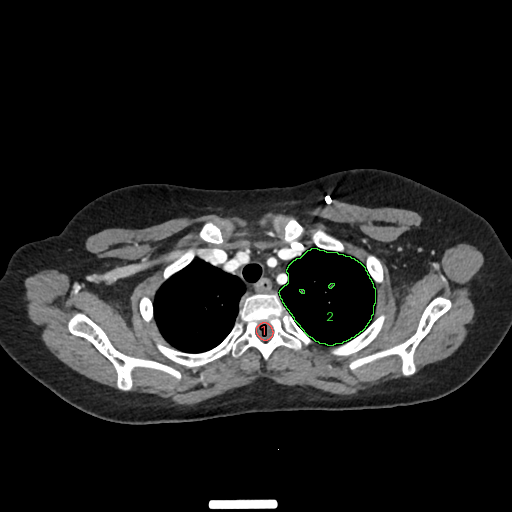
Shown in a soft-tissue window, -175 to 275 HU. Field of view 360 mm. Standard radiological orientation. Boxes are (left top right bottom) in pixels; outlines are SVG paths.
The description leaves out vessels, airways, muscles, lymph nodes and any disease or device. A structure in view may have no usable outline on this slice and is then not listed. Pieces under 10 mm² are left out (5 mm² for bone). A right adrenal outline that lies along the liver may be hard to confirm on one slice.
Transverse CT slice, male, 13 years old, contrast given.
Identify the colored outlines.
1: spinal canal
2: left lung
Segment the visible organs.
Spinal canal: (256 322 273 340). Right lung at outline M196 258L234 274L236 282L249 289L241 298L233 327L224 339L207 351L189 353L171 346L158 331L153 317V297L165 280Z; 31.4 cm². The left lung is at outline M311 248L354 258L365 267L375 288L371 319L362 331L342 343L327 345L308 336L294 320L278 292L288 282V265Z; 34.1 cm². Esophagus at (255 277 271 293); 1.1 cm². Bones at outline M78 314L84 315L97 325L104 332L111 345L120 353L133 358L157 362L172 368L178 372L180 376L178 378L166 371L151 367L134 366L130 371L131 386L128 389L119 387L118 374L113 363L86 338L75 335L70 331L68 325Z; (140 298 152 321); outline M258 294L276 297L281 307V311L276 317L284 332L290 336L293 335L287 331L283 321V318L287 316L292 319L309 341L305 343L301 340V345L298 348L278 345L266 358L255 346H249L237 357L232 355L230 349L223 355L196 366L178 363L159 349L158 346L161 345L183 354H202L218 346L237 325L241 327V332L236 338L239 339L246 332L248 325L241 313L246 300Z with a hole M270 315L276 316L270 321L274 328V334L264 344L256 337L254 328L257 320L266 319Z; outline M190 251L193 253L191 260L181 268L165 277L164 271L183 255Z; (200 223 222 243); (285 220 302 241); outline M319 231L339 242L343 248L338 250L326 249L318 246L314 241V235Z; outline M381 316H383L382 325L376 336L368 344L357 351L347 355H341L334 352L363 333Z; outline M436 298H444L448 300L451 305L449 309L432 324L429 331L415 347L413 351L414 371L412 373L405 374L403 372V360L401 356L396 353L378 357L353 369L350 367V365L356 360L383 352L407 341L417 331L420 319L425 309Z; (366 257 383 281). The skin surface is at outline M356 169L391 172L455 200L483 218L510 253V331L483 365L450 393L421 403L375 409L258 410L176 423H119L89 414L65 401L1 349L0 278L13 255L23 246L63 230L78 212L97 198L120 188L141 184L206 190L294 186Z.